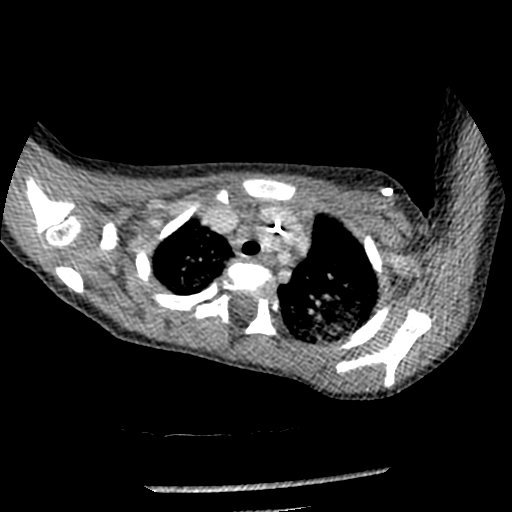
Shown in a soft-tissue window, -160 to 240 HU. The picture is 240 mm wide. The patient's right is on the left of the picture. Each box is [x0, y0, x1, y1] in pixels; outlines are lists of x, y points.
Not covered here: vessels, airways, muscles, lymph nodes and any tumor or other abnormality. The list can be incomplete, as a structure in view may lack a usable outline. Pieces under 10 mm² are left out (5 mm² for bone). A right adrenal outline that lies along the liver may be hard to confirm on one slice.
Axial CT image, 2 y, female, IV and oral contrast given.
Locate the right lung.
Outline 191,218 198,218 234,244 254,240 259,244 259,251 254,255 241,254 234,258 220,277 204,289 191,294 176,294 165,289 153,276 151,256 161,240.
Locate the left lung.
Outline 319,213 339,219 361,243 376,273 379,297 369,318 356,330 335,341 312,344 298,341 284,330 276,290 306,253 311,225.
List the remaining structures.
- Spinal canal: outline 239,293 246,293 251,295 256,302 255,317 249,324 242,326 234,324 230,319 228,312 228,303 230,298
- Esophagus: [238, 250, 279, 269]
- Skeleton: outline 32,180 50,201 73,204 73,207 63,220 65,221 70,216 73,216 79,224 79,231 68,243 60,246 51,244 46,238 46,228 38,233 35,215 28,199 28,182; [56, 267, 82, 291]; [100, 223, 116, 249]; [136, 251, 149, 280]; outline 214,283 217,289 216,292 210,298 199,301 188,310 171,309 163,306 157,300 157,297 160,294 172,294 177,296 189,296 197,294 207,289; outline 190,207 192,207 194,210 188,219 167,235 160,237 161,231 164,227; outline 223,295 227,297 227,319 224,320 218,313 212,316 205,316 203,318 196,317 196,308 198,306 208,304; [218, 190, 227, 203]; outline 235,263 251,263 262,266 268,270 270,276 253,290 245,288 227,288 225,287 225,281 231,285 234,284 233,280 228,274 228,270; outline 249,180 269,180 279,182 292,187 294,191 288,199 257,197 251,195 244,186 244,182; outline 261,298 267,300 267,308 270,317 270,323 275,331 272,334 265,334 259,332 248,333 246,331 251,322 257,316 258,304; outline 410,309 425,314 431,320 430,327 415,339 405,355 398,362 394,370 392,384 386,385 384,382 387,375 387,364 383,361 360,364 344,371 337,370 336,366 341,362 349,362 353,359 356,360 360,357 364,357 366,354 377,354 381,350 388,348 392,342 392,337 406,320; outline 381,310 385,310 386,315 380,324 380,328 369,339 363,343 352,346 350,348 346,348 343,346 349,343 352,340 353,335; [364, 237, 381, 271]
- Outer skin contour: outline 444,86 469,116 487,148 501,186 503,212 483,301 469,333 440,365 387,397 338,399 282,377 125,341 62,300 1,246 1,208 26,144 40,131 52,134 84,156 127,163 258,161 370,168 398,182 425,214 433,204 434,150